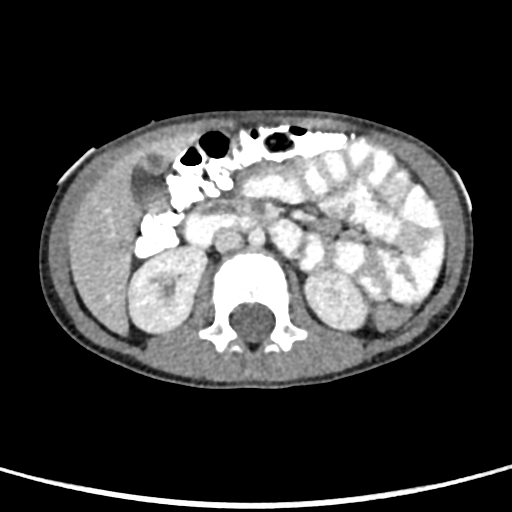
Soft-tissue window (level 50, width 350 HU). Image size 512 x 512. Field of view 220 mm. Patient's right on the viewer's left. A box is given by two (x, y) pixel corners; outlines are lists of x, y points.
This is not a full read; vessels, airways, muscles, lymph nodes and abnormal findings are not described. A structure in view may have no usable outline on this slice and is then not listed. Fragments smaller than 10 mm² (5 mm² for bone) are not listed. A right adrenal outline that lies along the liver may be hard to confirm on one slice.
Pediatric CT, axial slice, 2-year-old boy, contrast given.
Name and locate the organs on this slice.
[{"structure": "liver", "location": ["outline (189, 132) (198, 132) (199, 135) (174, 159) (160, 151) (145, 151) (134, 160) (129, 171) (129, 196) (142, 213) (125, 292) (128, 332) (122, 335) (106, 326) (91, 311) (78, 290) (69, 252) (72, 225) (86, 196) (119, 160) (147, 145)"]},
{"structure": "right kidney", "location": ["outline (185, 246) (197, 248) (206, 256) (193, 294) (191, 309) (177, 326) (168, 331) (145, 331) (135, 324) (129, 312) (128, 291) (132, 277) (148, 260) (168, 250)"]},
{"structure": "gallbladder", "location": ["(130, 152)-(172, 213)"]},
{"structure": "large intestine", "location": ["outline (244, 124) (293, 124) (344, 130) (355, 136) (344, 150) (327, 150) (311, 158) (294, 156) (281, 162) (261, 159) (237, 170) (230, 188) (218, 196) (207, 196) (182, 214) (177, 226) (179, 240) (176, 244) (139, 258) (135, 247) (143, 215) (160, 215) (173, 209) (171, 192) (164, 176) (166, 170) (207, 130)", "(372, 306)-(414, 332)"]},
{"structure": "duodenum", "location": ["(182, 212)-(255, 248)", "(267, 218)-(301, 258)"]},
{"structure": "small intestine", "location": ["outline (360, 136) (391, 152) (426, 190) (439, 212) (444, 233) (443, 258) (428, 294) (418, 305) (399, 301) (372, 303) (356, 282) (337, 267) (306, 274) (298, 266) (303, 254) (304, 230) (330, 240) (360, 243) (366, 237) (362, 225) (346, 224) (338, 217) (327, 215) (313, 203) (291, 205) (248, 198) (225, 211) (190, 211) (207, 198) (218, 198) (231, 190) (236, 173) (259, 162) (283, 164) (294, 158) (315, 159) (324, 152) (344, 152)"]},
{"structure": "spinal canal", "location": ["(233, 305)-(273, 341)"]},
{"structure": "pancreas", "location": ["(251, 208)-(263, 225)"]},
{"structure": "left kidney", "location": ["outline (324, 270) (337, 270) (343, 273) (363, 296) (366, 303) (366, 313) (362, 325) (358, 328) (342, 330) (332, 327) (324, 322) (309, 304) (305, 291) (306, 281) (313, 274)"]},
{"structure": "skeleton", "location": ["outline (247, 253) (260, 253) (272, 258) (283, 273) (288, 295) (289, 321) (307, 334) (303, 339) (294, 340) (286, 351) (277, 343) (277, 351) (266, 351) (268, 346) (275, 343) (270, 336) (276, 317) (268, 306) (258, 301) (243, 301) (228, 314) (228, 323) (236, 336) (221, 351) (217, 350) (211, 340) (199, 335) (201, 330) (214, 323) (213, 294) (216, 274) (226, 261) (238, 254)"]},
{"structure": "outer skin contour", "location": ["outline (255, 109) (319, 110) (372, 120) (418, 138) (449, 163) (466, 189) (473, 228) (469, 279) (451, 318) (421, 346) (381, 366) (334, 381) (271, 389) (199, 388) (162, 381) (117, 365) (78, 343) (52, 314) (39, 274) (42, 227) (64, 173) (93, 148) (150, 122) (189, 113)"]}]